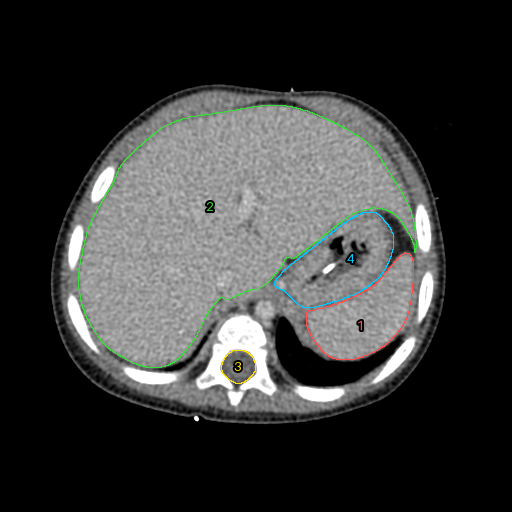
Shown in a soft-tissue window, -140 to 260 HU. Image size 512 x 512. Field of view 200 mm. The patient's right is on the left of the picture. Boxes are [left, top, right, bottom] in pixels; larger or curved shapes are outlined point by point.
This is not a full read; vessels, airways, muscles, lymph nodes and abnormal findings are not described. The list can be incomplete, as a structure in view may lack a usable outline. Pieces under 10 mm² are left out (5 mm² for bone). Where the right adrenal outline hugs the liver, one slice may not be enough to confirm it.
Pediatric CT, axial slice, male under 2 years old, IV and bladder contrast given.
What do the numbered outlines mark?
1: spleen
2: liver
3: spinal canal
4: stomach
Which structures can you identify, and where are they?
- Spinal canal: [221, 350, 255, 383]
- Left lung: outline 283,318 289,323 303,346 328,361 359,362 390,346 391,348 381,361 352,381 336,385 307,384 293,376 283,366 278,356 276,328; about 4.6 cm² on this slice
- Liver: outline 261,105 286,105 307,110 365,140 381,158 409,205 414,222 415,252 409,234 393,213 374,207 358,211 296,257 287,257 263,286 229,299 221,297 206,315 194,340 174,362 161,367 146,367 125,359 110,350 97,336 86,318 78,289 78,268 86,232 118,168 146,139 171,122 189,116; about 77.4 cm² on this slice
- Spleen: outline 404,252 409,253 413,260 413,283 409,311 401,328 384,346 362,357 336,359 325,354 308,331 306,312 336,304 369,288; about 9.7 cm² on this slice
- Stomach: outline 362,212 379,214 393,233 391,256 375,281 353,295 315,307 302,307 274,285 276,278 291,263 341,224; about 10.5 cm² on this slice
- Skeleton: [68, 226, 83, 268]; outline 71,295 76,299 78,303 87,326 89,336 95,345 97,351 92,349 88,345 73,324 68,310 68,299; [91, 167, 114, 202]; [124, 367, 176, 384]; outline 240,315 248,316 261,326 266,339 261,348 266,351 267,373 275,390 268,394 256,387 242,389 242,396 234,405 228,396 230,390 227,387 215,383 200,388 196,381 208,367 213,355 214,344 221,342 218,339 218,332 221,327 230,318 with a hole 233,349 248,351 253,356 257,368 256,373 240,386 239,392 231,390 231,383 219,368 225,355; [296, 386, 343, 401]; outline 409,338 414,339 413,347 404,360 388,375 374,382 375,378 384,368 388,361 402,344; [415, 205, 430, 251]; [418, 272, 433, 320]
- Outer skin contour: outline 201,85 249,85 280,91 345,93 383,113 401,131 418,156 428,178 440,222 446,268 444,295 438,322 420,361 399,386 379,400 347,412 301,422 246,424 205,420 143,407 110,394 94,384 69,355 57,327 51,297 53,255 67,208 95,158 122,127 160,99